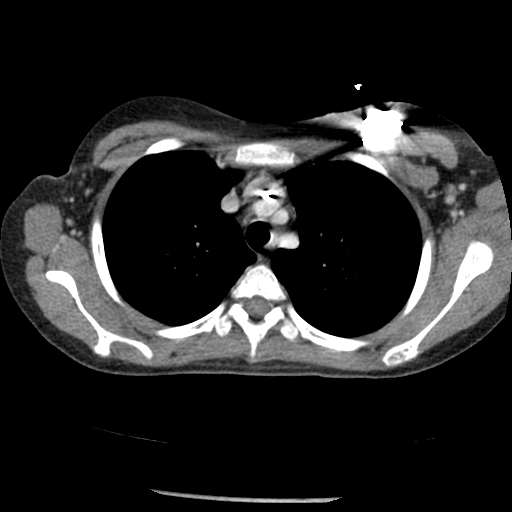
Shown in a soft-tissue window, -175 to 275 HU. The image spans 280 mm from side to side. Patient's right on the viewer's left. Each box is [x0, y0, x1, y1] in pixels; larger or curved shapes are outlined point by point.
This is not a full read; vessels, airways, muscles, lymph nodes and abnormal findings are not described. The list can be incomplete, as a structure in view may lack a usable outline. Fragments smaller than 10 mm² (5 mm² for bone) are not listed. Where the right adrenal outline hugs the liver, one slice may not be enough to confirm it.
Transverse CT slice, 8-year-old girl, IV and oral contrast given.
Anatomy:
The spinal canal is at [246, 297, 268, 317]. Right lung at outline 190,151 202,152 222,172 240,173 239,180 221,197 219,207 237,223 255,260 243,269 210,311 187,323 170,325 137,309 114,283 104,247 104,214 116,185 139,160 164,152. Left lung: outline 322,162 351,162 387,179 413,211 421,236 415,279 404,303 381,326 359,335 336,335 309,323 296,310 288,290 272,268 272,256 277,250 294,250 300,245 298,214 286,176 297,168 309,169. Esophagus: [260, 246, 273, 263]. Bones at outline 51,270 61,270 67,272 73,278 79,300 83,308 102,328 122,338 134,340 144,344 150,350 151,356 147,357 136,346 126,341 121,341 117,339 112,340 109,343 109,350 106,355 95,351 94,348 99,340 97,331 82,313 70,292 60,283 53,282 46,277 46,273; outline 96,224 99,226 101,232 105,262 109,277 118,299 117,300 114,299 107,292 97,272 92,246 92,232; [146, 139, 180, 153]; outline 221,305 223,306 223,308 219,317 221,318 225,316 226,320 230,325 228,331 222,335 220,335 217,332 215,326 209,331 197,332 179,339 170,338 160,333 161,331 169,328 184,326 195,322; outline 234,304 239,304 241,306 247,314 247,322 255,326 263,324 265,322 265,315 274,308 280,308 283,314 283,316 269,327 263,336 258,340 253,355 251,354 252,345 248,336 241,325 229,313 231,307; [234, 266, 284, 299]; [236, 144, 293, 164]; outline 290,307 304,321 317,330 331,336 354,340 362,343 352,350 338,351 315,343 310,339 304,337 299,330 293,338 291,339 286,337 282,333 281,329 288,322 291,322 292,325 294,327 295,326 289,312; [351, 154, 386, 174]; outline 473,242 483,243 491,250 492,258 490,266 468,283 451,307 420,340 416,348 416,354 413,357 393,364 386,363 383,358 389,350 415,337 447,305 454,291 454,284 459,267 468,248; outline 427,242 430,243 430,267 428,278 419,299 414,306 406,313 405,311 416,283 416,278 422,257 422,251. Skin surface at outline 152,95 178,96 233,116 262,121 292,121 389,103 407,104 453,121 491,160 510,210 510,299 500,320 481,340 457,356 430,369 400,377 118,375 91,369 73,360 38,332 1,278 1,217 30,182 62,171 85,135 104,115 125,102.